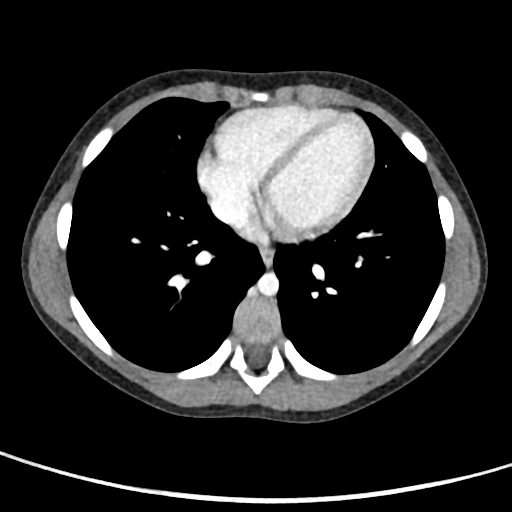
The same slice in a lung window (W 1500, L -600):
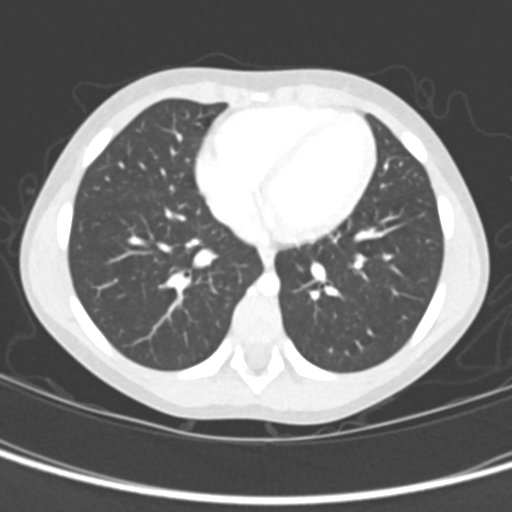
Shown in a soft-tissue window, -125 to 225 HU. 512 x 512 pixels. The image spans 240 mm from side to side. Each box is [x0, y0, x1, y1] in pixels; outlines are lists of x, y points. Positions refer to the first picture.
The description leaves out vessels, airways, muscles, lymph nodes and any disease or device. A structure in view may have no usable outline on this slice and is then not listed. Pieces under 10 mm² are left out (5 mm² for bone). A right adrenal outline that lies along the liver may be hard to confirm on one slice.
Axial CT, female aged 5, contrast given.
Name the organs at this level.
Right lung, heart, spinal canal, esophagus and left lung.
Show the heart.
Outline 261,105 297,105 341,111 359,118 370,132 373,162 363,189 337,222 311,237 283,242 246,239 220,220 204,197 197,167 208,139 231,114; about 42.7 cm² on this slice.
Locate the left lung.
Outline 366,114 380,120 423,165 437,203 443,233 443,262 427,308 407,342 378,365 362,371 337,373 303,357 286,334 278,304 280,278 274,268 274,257 283,248 312,244 329,234 352,212 362,197 376,165 376,142 365,119 with a hole 371,227 376,231 387,231 378,238 355,239 359,231 with a hole 359,253 366,259 357,270 353,262 with a hole 315,261 326,270 325,282 316,281 309,270 with a hole 326,285 331,285 340,294 329,296 323,289; about 53.6 cm² on this slice.
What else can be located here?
- Right lung: outline 167,98 184,98 200,104 226,103 197,152 195,183 214,218 240,240 254,246 263,265 262,273 235,306 229,330 217,348 206,359 176,371 145,367 125,357 86,312 74,290 68,268 74,199 84,172 131,120 145,108 with a hole 201,249 209,249 216,256 208,266 196,268 193,257 with a hole 178,271 182,271 190,283 182,291 182,302 167,316 167,309 176,300 177,292 163,284; about 74.4 cm² on this slice
- Spinal canal: [245, 343, 270, 368]
- Esophagus: [262, 249, 273, 265]
- Skeleton: [57, 204, 71, 247]; outline 72,297 77,300 93,325 106,341 111,352 109,354 98,347 79,324 71,308 70,299; outline 106,129 111,131 109,139 103,148 86,165 84,165 83,159 88,146 99,133; outline 226,340 230,342 230,351 215,372 210,375 187,379 178,376 180,373 206,361 219,349; outline 238,346 242,351 243,360 246,365 246,368 243,372 256,378 265,376 269,373 268,365 272,358 272,352 275,347 277,349 283,363 283,368 261,389 259,393 256,393 244,380 240,372 232,367 230,364 236,348; [253, 94, 266, 100]; outline 287,341 291,343 294,349 305,361 320,370 331,374 334,377 332,379 325,380 315,379 300,374 286,355 285,343; [402, 133, 426, 161]; outline 442,284 444,286 445,292 440,310 424,336 419,341 414,343 414,335 438,288; [438, 196, 453, 237]
- Outer skin contour: outline 182,69 340,72 389,92 432,131 457,170 476,211 485,241 487,277 479,306 466,328 448,350 419,376 366,407 327,421 293,423 249,417 188,417 153,407 104,380 65,348 44,325 26,293 21,252 28,221 54,167 84,123 109,99 142,79